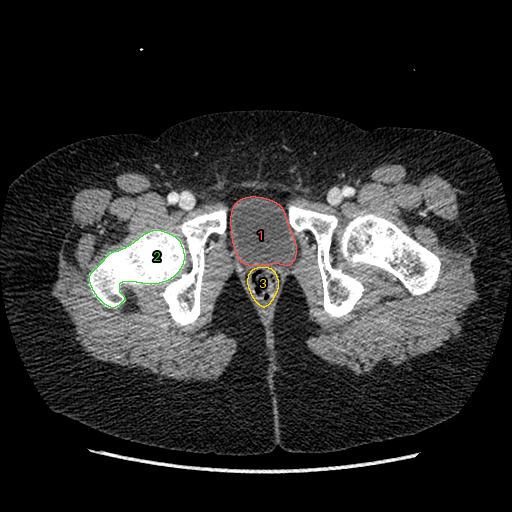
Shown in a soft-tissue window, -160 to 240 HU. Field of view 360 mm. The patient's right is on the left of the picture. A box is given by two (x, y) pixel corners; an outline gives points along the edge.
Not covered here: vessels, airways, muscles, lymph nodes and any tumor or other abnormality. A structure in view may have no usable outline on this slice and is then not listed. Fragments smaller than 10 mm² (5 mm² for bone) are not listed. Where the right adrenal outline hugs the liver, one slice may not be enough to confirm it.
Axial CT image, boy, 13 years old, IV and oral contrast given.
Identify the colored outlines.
1: urinary bladder
2: right proximal femur
3: rectum
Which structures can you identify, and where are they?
Urinary bladder: outline (250, 196) (272, 200) (282, 207) (296, 245) (295, 258) (291, 264) (248, 265) (238, 258) (232, 242) (230, 216) (234, 204)
Rectum: (247, 267)-(278, 307)
Right proximal femur: outline (152, 230) (167, 232) (180, 241) (184, 253) (181, 268) (173, 277) (159, 283) (123, 281) (119, 284) (119, 291) (125, 299) (115, 307) (104, 304) (92, 290) (89, 282) (90, 273) (109, 253) (124, 248)
Left proximal femur: outline (363, 215) (373, 215) (387, 221) (437, 257) (438, 275) (428, 290) (420, 294) (412, 293) (390, 270) (365, 261) (351, 261) (344, 255) (342, 251) (344, 233) (356, 218)
Other bones: outline (220, 210) (225, 212) (225, 229) (222, 233) (212, 231) (201, 247) (203, 249) (204, 271) (200, 286) (200, 313) (192, 322) (181, 324) (172, 317) (169, 311) (170, 307) (162, 295) (171, 283) (180, 279) (183, 274) (187, 275) (192, 270) (193, 263) (188, 239) (181, 227) (185, 222) (198, 216); outline (293, 206) (333, 216) (337, 220) (330, 238) (329, 263) (334, 270) (340, 270) (344, 275) (355, 279) (363, 288) (360, 297) (346, 314) (333, 316) (324, 308) (323, 284) (317, 262) (319, 244) (316, 236) (309, 228) (298, 231) (291, 225) (289, 209)
Skin surface: outline (242, 110) (308, 112) (339, 118) (366, 129) (437, 130) (470, 140) (488, 153) (510, 217) (510, 294) (497, 338) (479, 379) (460, 408) (442, 423) (408, 437) (335, 453) (292, 453) (276, 449) (251, 457) (222, 457) (168, 451) (112, 437) (62, 415) (41, 394) (22, 359) (1, 294) (1, 217) (14, 181) (45, 156) (80, 140) (114, 134) (157, 136) (191, 118)